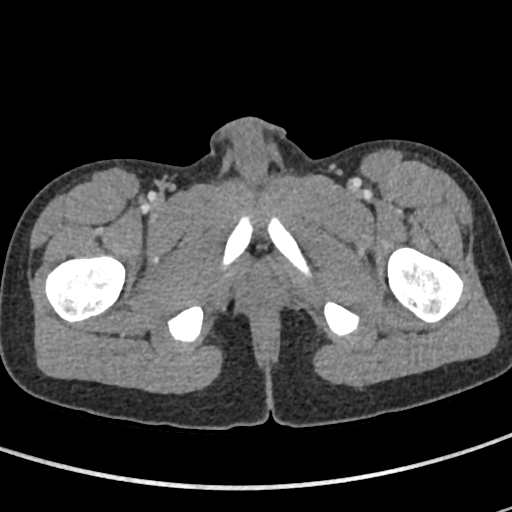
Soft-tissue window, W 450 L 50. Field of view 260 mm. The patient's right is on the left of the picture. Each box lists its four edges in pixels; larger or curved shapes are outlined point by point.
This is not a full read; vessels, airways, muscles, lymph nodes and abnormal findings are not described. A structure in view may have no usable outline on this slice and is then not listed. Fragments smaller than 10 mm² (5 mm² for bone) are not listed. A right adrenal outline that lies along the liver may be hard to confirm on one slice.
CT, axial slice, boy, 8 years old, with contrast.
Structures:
Rectum: left=253, top=284, right=266, bottom=301. Right proximal femur at outline (98, 256) (115, 258) (124, 267) (125, 278) (117, 299) (102, 312) (87, 319) (80, 321) (63, 319) (48, 300) (46, 294) (48, 275) (67, 260). Left proximal femur at outline (401, 247) (413, 248) (442, 262) (454, 270) (463, 282) (462, 292) (456, 304) (435, 323) (427, 323) (413, 314) (390, 289) (387, 275) (388, 258). The other bones are at left=168, top=306, right=202, bottom=341; outline (243, 217) (248, 218) (252, 228) (249, 241) (243, 251) (237, 257) (228, 264) (224, 264) (223, 259) (228, 238); outline (273, 218) (276, 218) (279, 221) (296, 243) (299, 252) (308, 269) (308, 272) (306, 274) (294, 265) (278, 249) (270, 237) (268, 226); left=324, top=302, right=358, bottom=335. The outer skin contour is at outline (243, 117) (259, 118) (276, 125) (302, 149) (317, 156) (363, 142) (401, 139) (431, 146) (459, 163) (480, 187) (510, 246) (510, 372) (435, 403) (316, 428) (267, 423) (223, 431) (197, 431) (145, 425) (54, 405) (23, 390) (1, 368) (0, 276) (1, 259) (20, 216) (33, 197) (61, 174) (100, 160) (138, 159) (167, 164) (191, 162) (205, 151) (222, 126).